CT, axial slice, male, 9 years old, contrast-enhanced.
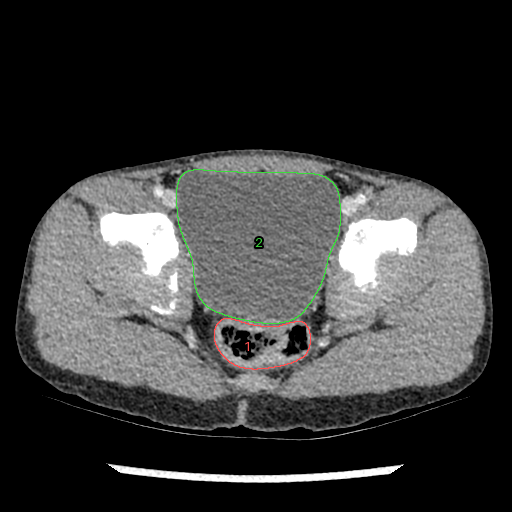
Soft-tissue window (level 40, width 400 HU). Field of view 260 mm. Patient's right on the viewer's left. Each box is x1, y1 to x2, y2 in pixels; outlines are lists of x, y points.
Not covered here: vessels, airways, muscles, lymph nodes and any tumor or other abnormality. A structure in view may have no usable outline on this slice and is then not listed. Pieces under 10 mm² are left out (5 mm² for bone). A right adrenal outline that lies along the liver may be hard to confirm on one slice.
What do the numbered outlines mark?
1: rectum
2: urinary bladder
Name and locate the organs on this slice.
- Urinary bladder: outline [193, 169, 314, 173, 325, 176, 336, 186, 340, 203, 339, 232, 321, 284, 300, 315, 279, 323, 254, 322, 216, 312, 199, 298, 192, 260, 180, 231, 176, 207, 178, 180, 184, 172]
- Rectum: outline [223, 318, 261, 326, 278, 326, 302, 321, 309, 329, 309, 348, 303, 357, 284, 365, 257, 369, 239, 367, 229, 362, 220, 353, 214, 341, 215, 326]
- Skeleton: outline [113, 212, 119, 214, 158, 212, 163, 214, 173, 227, 178, 247, 177, 254, 167, 261, 156, 275, 145, 273, 144, 257, 136, 245, 129, 241, 111, 244, 103, 238, 100, 220, 103, 216]; x1=155 y1=303 x2=173 y2=314; x1=169 y1=274 x2=177 y2=290; outline [400, 218, 406, 218, 415, 225, 416, 241, 413, 250, 404, 254, 397, 251, 382, 253, 375, 263, 375, 285, 369, 283, 364, 288, 359, 287, 354, 281, 354, 276, 339, 262, 339, 253, 350, 225, 364, 219, 396, 220]
- Outer skin contour: outline [245, 148, 307, 152, 408, 175, 433, 185, 462, 209, 475, 226, 485, 249, 492, 301, 491, 343, 487, 360, 467, 387, 441, 401, 342, 429, 277, 433, 246, 429, 194, 430, 162, 425, 98, 407, 59, 391, 26, 364, 16, 339, 16, 310, 26, 255, 41, 217, 66, 189, 82, 178, 113, 168, 200, 152]